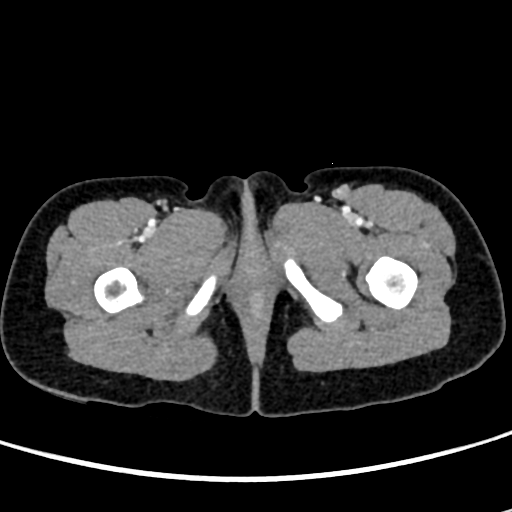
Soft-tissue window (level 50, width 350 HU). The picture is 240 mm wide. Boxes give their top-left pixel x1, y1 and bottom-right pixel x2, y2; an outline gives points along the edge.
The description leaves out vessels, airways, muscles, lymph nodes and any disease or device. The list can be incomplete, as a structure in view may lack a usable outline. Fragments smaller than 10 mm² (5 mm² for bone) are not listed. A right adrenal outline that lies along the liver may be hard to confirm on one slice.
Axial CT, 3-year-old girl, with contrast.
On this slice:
| Label | Position |
|---|---|
| Right proximal femur | outline [118, 267, 126, 267, 132, 272, 137, 281, 137, 290, 144, 298, 140, 303, 136, 303, 121, 311, 108, 313, 96, 302, 94, 297, 94, 283, 101, 274] |
| Left proximal femur | outline [385, 254, 406, 263, 417, 274, 417, 287, 409, 303, 403, 309, 393, 309, 379, 302, 369, 292, 364, 282, 364, 277, 372, 264, 380, 256] |
| Other bones | outline [212, 276, 214, 277, 215, 282, 207, 302, 197, 313, 189, 314, 187, 312, 187, 308, 191, 301, 205, 281]; outline [289, 259, 291, 259, 295, 263, 301, 270, 307, 281, 316, 290, 341, 306, 341, 314, 334, 320, 324, 321, 319, 317, 301, 292, 289, 280, 286, 275, 285, 267, 285, 263] |
| Skin surface | outline [340, 166, 396, 166, 435, 179, 452, 192, 468, 211, 491, 254, 507, 311, 504, 337, 481, 366, 433, 395, 404, 404, 314, 413, 289, 419, 214, 415, 167, 404, 123, 407, 76, 402, 46, 393, 26, 382, 1, 355, 1, 284, 31, 218, 46, 200, 63, 188, 94, 178, 160, 175, 176, 179, 193, 190, 201, 190, 226, 176, 268, 172, 290, 182, 299, 182, 318, 170] |